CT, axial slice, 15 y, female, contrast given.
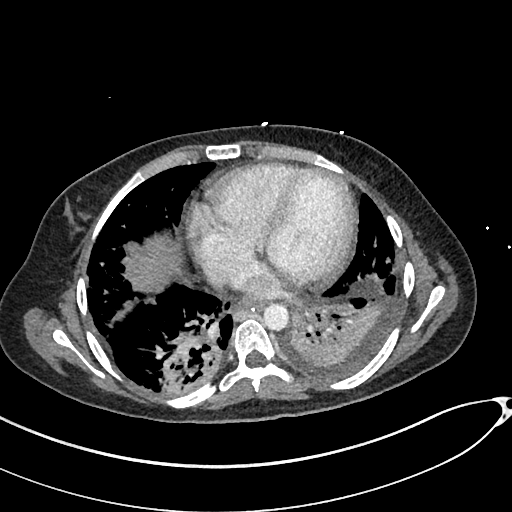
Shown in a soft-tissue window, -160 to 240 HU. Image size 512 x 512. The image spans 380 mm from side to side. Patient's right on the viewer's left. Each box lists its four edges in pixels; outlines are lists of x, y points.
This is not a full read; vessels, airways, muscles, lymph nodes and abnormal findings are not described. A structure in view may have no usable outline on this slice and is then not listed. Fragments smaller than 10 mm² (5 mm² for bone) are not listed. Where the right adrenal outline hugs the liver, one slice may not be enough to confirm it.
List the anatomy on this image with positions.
[{"structure": "right breast", "location": ["left=61, top=193, right=91, bottom=237"]},
{"structure": "right lung", "location": ["outline (202, 162) (209, 162) (213, 167) (190, 191) (177, 223) (172, 222) (139, 241) (131, 239) (122, 245) (121, 275) (131, 290) (112, 316) (110, 321) (113, 324) (122, 322) (139, 306) (156, 306) (160, 297) (174, 285) (209, 294) (220, 302) (216, 310) (198, 312) (186, 321) (183, 324) (185, 329) (169, 339) (165, 348) (155, 345) (154, 357) (161, 364) (157, 388) (153, 389) (137, 383) (120, 369) (108, 337) (96, 326) (88, 305) (88, 265) (92, 248) (106, 221) (132, 190) (165, 170)", "left=220, top=316, right=232, bottom=347"]},
{"structure": "liver", "location": ["outline (165, 230) (171, 231) (180, 240) (184, 253) (183, 265) (179, 273) (161, 292) (151, 294) (136, 291) (133, 289) (131, 281) (125, 277) (126, 266) (122, 261) (127, 255) (126, 246) (129, 243) (141, 245) (149, 236)"]},
{"structure": "heart", "location": ["outline (246, 159) (326, 168) (352, 186) (358, 204) (353, 256) (344, 271) (324, 290) (294, 300) (229, 296) (209, 288) (196, 273) (182, 229) (186, 200) (216, 169)"]},
{"structure": "esophagus", "location": ["left=242, top=300, right=264, bottom=314"]},
{"structure": "spinal canal", "location": ["left=245, top=351, right=265, bottom=367"]},
{"structure": "left lung", "location": ["outline (363, 195) (371, 200) (381, 214) (393, 242) (393, 255) (385, 258) (385, 263) (389, 265) (389, 269) (385, 274) (380, 274) (374, 269) (376, 262) (374, 260) (371, 263) (370, 271) (363, 274) (358, 272) (353, 280) (343, 284) (346, 289) (344, 291) (331, 295) (328, 292) (348, 269) (356, 254) (358, 232) (360, 230) (358, 227) (360, 223) (360, 199)"]},
{"structure": "bones", "location": ["outline (57, 329) (61, 330) (66, 335) (75, 349) (92, 367) (100, 371) (104, 375) (103, 377) (100, 377) (94, 373) (75, 351) (67, 346) (59, 344) (53, 338) (53, 333)", "left=76, top=279, right=86, bottom=314", "outline (88, 332) (96, 339) (108, 359) (111, 369) (119, 378) (112, 375) (94, 355) (88, 343)", "outline (138, 173) (142, 175) (144, 179) (124, 195) (111, 211) (95, 236) (93, 236) (95, 227) (109, 203) (117, 193)", "outline (206, 384) (208, 384) (210, 387) (214, 387) (215, 389) (213, 393) (204, 400) (193, 405) (179, 408) (174, 407) (168, 403) (169, 401) (176, 398) (186, 396)", "left=206, top=145, right=239, bottom=159", "outline (250, 319) (260, 324) (265, 331) (271, 344) (273, 355) (268, 359) (254, 347) (246, 355) (245, 364) (249, 368) (264, 368) (268, 364) (273, 364) (282, 369) (289, 376) (289, 379) (287, 381) (274, 374) (265, 375) (259, 380) (258, 390) (256, 391) (252, 385) (253, 380) (251, 378) (241, 377) (227, 389) (222, 391) (220, 389) (221, 381) (225, 376) (233, 372) (238, 367) (239, 363) (238, 352) (235, 347) (236, 330) (241, 324)", "outline (318, 156) (334, 164) (341, 171) (337, 172) (314, 163)", "outline (396, 329) (398, 330) (397, 338) (391, 352) (384, 362) (368, 378) (351, 388) (336, 389) (331, 386) (335, 383) (351, 377) (363, 369) (377, 355) (391, 333)", "outline (388, 216) (390, 216) (396, 222) (401, 232) (401, 245) (399, 246) (396, 243) (390, 231) (387, 222)", "left=403, top=263, right=414, bottom=296", "outline (438, 286) (441, 286) (444, 289) (443, 295) (428, 312) (419, 327) (416, 330) (412, 331) (411, 329) (413, 325) (421, 317) (428, 305) (428, 301) (432, 290)"]},
{"structure": "skin surface", "location": ["outline (259, 124) (306, 126) (345, 134) (385, 155) (414, 183) (463, 247) (475, 279) (473, 319) (462, 343) (449, 358) (411, 381) (375, 397) (329, 411) (244, 423) (165, 423) (120, 415) (70, 399) (25, 373) (1, 351) (1, 293) (24, 262) (47, 210) (66, 188) (107, 162) (156, 140)"]}]